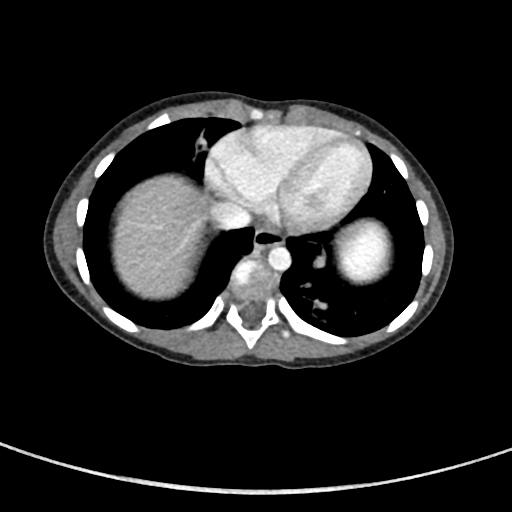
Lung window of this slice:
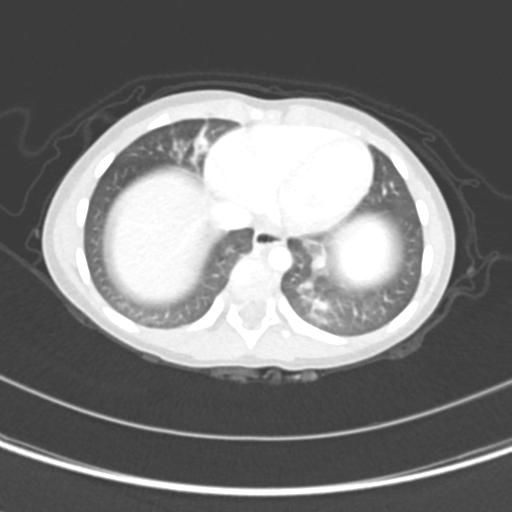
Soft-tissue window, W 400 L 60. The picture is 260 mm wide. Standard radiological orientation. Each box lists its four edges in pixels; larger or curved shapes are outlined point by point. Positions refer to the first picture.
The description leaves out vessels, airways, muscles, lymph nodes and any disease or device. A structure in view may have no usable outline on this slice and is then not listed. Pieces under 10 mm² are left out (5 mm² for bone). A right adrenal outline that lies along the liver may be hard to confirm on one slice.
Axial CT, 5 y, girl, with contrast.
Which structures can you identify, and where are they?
[{"structure": "spinal canal", "location": ["left=241, top=304, right=263, bottom=322"]},
{"structure": "right lung", "location": ["outline (192, 118) (219, 118) (236, 125) (215, 140) (207, 137) (206, 125) (199, 130) (193, 140) (193, 154) (189, 161) (195, 166) (200, 157) (202, 162) (194, 171) (176, 165) (157, 169) (134, 181) (117, 196) (103, 229) (103, 261) (107, 274) (121, 297) (147, 307) (166, 308) (195, 288) (212, 247) (224, 235) (234, 230) (251, 229) (251, 248) (235, 260) (225, 286) (200, 317) (176, 327) (149, 327) (115, 309) (96, 288) (84, 252) (86, 215) (100, 177) (122, 150) (151, 130)"], "area": "about 27.5 cm² on this slice"},
{"structure": "left lung", "location": ["outline (371, 146) (391, 161) (413, 199) (423, 237) (421, 272) (411, 300) (391, 320) (372, 331) (339, 335) (323, 327) (332, 321) (326, 315) (333, 310) (327, 299) (315, 296) (313, 278) (306, 279) (296, 288) (303, 302) (311, 306) (308, 320) (295, 311) (282, 292) (282, 277) (294, 262) (287, 242) (290, 238) (299, 239) (311, 258) (313, 276) (329, 277) (347, 292) (375, 288) (394, 275) (402, 260) (398, 232) (378, 213) (354, 214) (372, 185) (374, 161)"], "area": "about 23.7 cm² on this slice"},
{"structure": "heart", "location": ["outline (276, 125) (335, 130) (351, 136) (365, 148) (371, 162) (368, 185) (349, 211) (332, 225) (300, 234) (282, 233) (224, 208) (208, 193) (205, 168) (214, 145) (237, 130)"], "area": "about 37.0 cm² on this slice"},
{"structure": "esophagus", "location": ["left=254, top=230, right=283, bottom=247"], "area": "about 1.1 cm² on this slice"},
{"structure": "liver", "location": ["outline (163, 175) (181, 176) (204, 192) (212, 232) (187, 286) (172, 297) (149, 299) (130, 291) (120, 279) (112, 251) (113, 219) (119, 202) (130, 190)", "outline (360, 219) (362, 220) (337, 244) (335, 242) (336, 234) (349, 224)"], "area": "about 26.1 cm² on this slice"},
{"structure": "stomach", "location": ["outline (367, 221) (380, 225) (387, 233) (390, 245) (389, 259) (385, 270) (377, 278) (367, 283) (355, 283) (347, 279) (342, 273) (337, 250) (339, 245) (360, 224)"], "area": "about 6.5 cm² on this slice"},
{"structure": "skeleton", "location": ["left=76, top=199, right=87, bottom=225", "left=76, top=249, right=89, bottom=283", "left=95, top=154, right=113, bottom=176", "left=104, top=308, right=137, bottom=331", "left=149, top=114, right=169, bottom=128", "outline (218, 297) (221, 298) (223, 306) (213, 322) (210, 325) (199, 329) (190, 329) (190, 327) (193, 324) (200, 320) (210, 310)", "outline (270, 299) (274, 301) (274, 312) (278, 320) (277, 322) (268, 325) (257, 338) (252, 347) (249, 348) (241, 334) (227, 320) (226, 317) (228, 312) (232, 305) (235, 306) (237, 314) (242, 321) (241, 326) (249, 331) (258, 330) (262, 326) (261, 322) (266, 315) (267, 302)", "left=234, top=261, right=256, bottom=283", "left=252, top=110, right=261, bottom=117", "outline (282, 297) (285, 299) (294, 313) (300, 319) (319, 330) (341, 338) (345, 341) (343, 343) (334, 344) (297, 332) (291, 326) (288, 319) (280, 310) (279, 300)", "left=387, top=301, right=417, bottom=331", "left=391, top=154, right=407, bottom=177", "left=416, top=200, right=428, bottom=224", "left=422, top=245, right=433, bottom=274"]},
{"structure": "outer skin contour", "location": ["outline (192, 92) (229, 92) (263, 100) (331, 102) (369, 116) (406, 147) (437, 188) (453, 235) (451, 266) (443, 291) (432, 310) (413, 330) (376, 353) (334, 366) (195, 366) (170, 361) (127, 343) (102, 327) (67, 297) (52, 276) (44, 253) (46, 219) (62, 182) (88, 150) (122, 119) (158, 100)"]}]